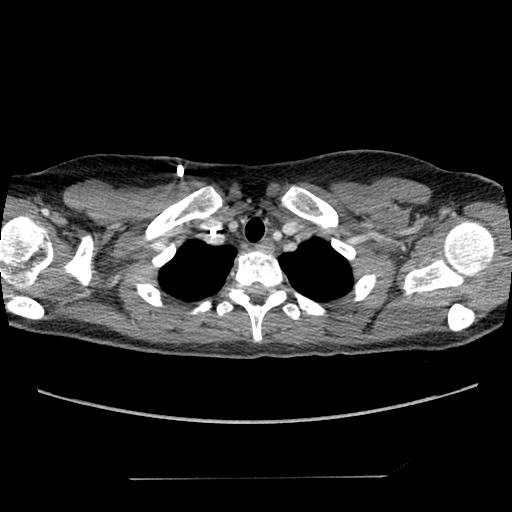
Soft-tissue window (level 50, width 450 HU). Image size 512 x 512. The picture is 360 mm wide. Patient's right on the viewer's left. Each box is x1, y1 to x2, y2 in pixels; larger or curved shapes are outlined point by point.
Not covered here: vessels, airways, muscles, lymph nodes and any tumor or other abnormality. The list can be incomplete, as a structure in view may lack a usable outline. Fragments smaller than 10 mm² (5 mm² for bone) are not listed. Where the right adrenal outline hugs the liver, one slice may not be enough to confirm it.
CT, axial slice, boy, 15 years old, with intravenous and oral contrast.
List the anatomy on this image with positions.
- Spinal canal: outline [256, 282, 264, 285, 268, 291, 268, 295, 266, 298, 260, 301, 252, 299, 247, 292, 247, 288, 251, 284]
- Right lung: outline [190, 240, 199, 240, 215, 247, 230, 246, 235, 250, 233, 262, 218, 290, 211, 295, 192, 301, 169, 293, 160, 284, 160, 271, 163, 266]; about 16.1 cm² on this slice
- Left lung: outline [312, 238, 325, 241, 345, 259, 352, 280, 351, 287, 346, 293, 331, 299, 317, 301, 293, 287, 280, 265, 280, 257, 283, 254, 294, 252, 302, 243]; about 15.8 cm² on this slice
- Esophagus: x1=256 y1=239 x2=273 y2=252
- Skeleton: outline [20, 216, 27, 217, 38, 227, 46, 228, 52, 239, 52, 260, 38, 272, 33, 283, 26, 286, 9, 283, 3, 276, 0, 266, 3, 227]; outline [17, 296, 27, 297, 38, 303, 43, 309, 42, 316, 38, 318, 30, 318, 11, 311, 8, 308, 7, 304, 13, 299, 12, 297]; outline [86, 236, 90, 237, 93, 243, 93, 249, 90, 259, 91, 276, 87, 284, 84, 285, 73, 274, 70, 273, 65, 268, 65, 266, 73, 259, 79, 245, 82, 242, 82, 239]; outline [138, 284, 151, 284, 158, 291, 159, 300, 161, 304, 159, 306, 155, 306, 148, 303, 138, 293]; outline [205, 187, 212, 188, 221, 198, 222, 201, 219, 207, 206, 217, 192, 218, 174, 226, 170, 230, 166, 231, 166, 234, 151, 238, 148, 237, 146, 231, 147, 227, 166, 208]; outline [172, 245, 175, 247, 175, 253, 172, 257, 160, 266, 155, 266, 152, 260]; x1=196 y1=302 x2=210 y2=311; x1=217 y1=302 x2=232 y2=315; outline [256, 251, 270, 255, 276, 260, 282, 277, 279, 283, 268, 287, 259, 281, 253, 281, 249, 285, 242, 286, 240, 288, 249, 298, 249, 303, 253, 306, 261, 307, 273, 293, 273, 290, 282, 290, 285, 292, 285, 299, 281, 303, 271, 307, 264, 314, 260, 330, 261, 339, 259, 340, 255, 340, 253, 337, 251, 320, 247, 310, 228, 295, 231, 291, 230, 288, 238, 288, 239, 282, 235, 278, 238, 271, 239, 257]; outline [291, 187, 307, 190, 331, 206, 337, 214, 337, 224, 333, 227, 323, 227, 293, 212, 282, 201, 283, 196]; x1=283 y1=304 x2=300 y2=319; outline [296, 294, 299, 294, 316, 303, 322, 309, 321, 313, 318, 315, 307, 313, 306, 310, 300, 306]; outline [333, 238, 351, 246, 356, 253, 354, 257, 352, 259, 349, 259, 336, 250, 331, 244]; outline [365, 275, 373, 275, 375, 277, 374, 285, 363, 299, 357, 300, 355, 298, 356, 284]; outline [437, 260, 442, 260, 446, 266, 461, 276, 462, 282, 457, 286, 440, 287, 421, 292, 413, 291, 410, 294, 407, 294, 404, 288, 406, 276, 411, 271, 426, 267]; outline [464, 222, 475, 223, 484, 228, 493, 239, 494, 251, 490, 260, 484, 267, 471, 275, 466, 275, 458, 271, 449, 262, 444, 250, 448, 234, 456, 226]; outline [455, 304, 460, 304, 465, 308, 469, 309, 474, 315, 473, 320, 469, 325, 458, 330, 452, 329, 448, 323, 448, 312, 450, 308]
- Outer skin contour: outline [358, 149, 405, 154, 445, 170, 478, 174, 498, 185, 510, 215, 511, 282, 503, 317, 490, 335, 468, 345, 438, 351, 234, 359, 135, 351, 26, 331, 9, 319, 1, 297, 1, 215, 12, 182, 22, 174, 93, 154, 171, 156, 199, 162, 255, 165]